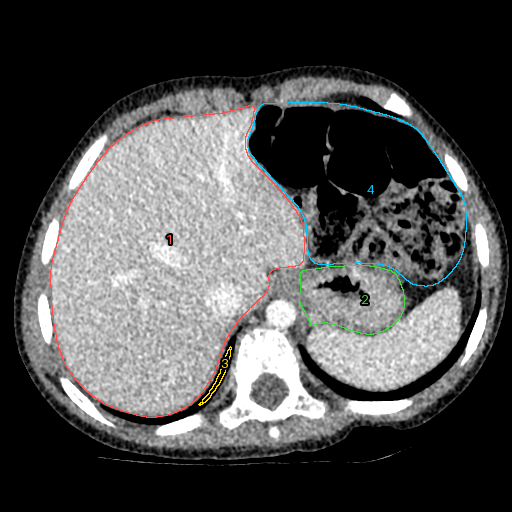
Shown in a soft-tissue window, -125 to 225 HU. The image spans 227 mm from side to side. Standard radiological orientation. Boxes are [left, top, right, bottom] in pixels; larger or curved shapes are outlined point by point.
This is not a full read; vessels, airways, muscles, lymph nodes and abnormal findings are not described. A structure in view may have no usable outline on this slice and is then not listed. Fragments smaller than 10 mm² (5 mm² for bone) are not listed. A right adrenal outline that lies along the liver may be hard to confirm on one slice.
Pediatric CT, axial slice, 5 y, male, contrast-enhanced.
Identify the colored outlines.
1: liver
2: stomach
3: right lung
4: large bowel
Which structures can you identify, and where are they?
| Label | Position |
|---|---|
| Vertebral canal | [249, 374, 289, 409] |
| Right lung | outline 230,346 231,349 227,367 219,384 210,397 205,402 199,405 198,404 209,392 209,390 215,382 220,372 224,357 |
| Esophagus | [271, 270, 299, 297]; area 1.4 cm² |
| Liver | outline 248,105 252,105 254,111 245,137 247,154 299,215 304,236 303,261 269,273 267,291 233,327 211,379 189,405 156,417 136,415 107,405 92,396 73,377 56,340 50,269 66,210 100,157 133,129 158,119 221,113; area 106.0 cm² |
| Spleen | outline 447,286 455,288 460,301 457,341 439,363 403,385 373,391 346,383 321,368 306,348 308,333 320,324 361,336 381,334 395,326 427,297; area 17.6 cm² |
| Stomach | outline 344,265 376,266 397,275 403,289 404,307 395,323 373,334 326,322 310,324 299,302 300,272; area 12.0 cm² |
| Large bowel | outline 288,102 356,106 403,120 422,134 456,185 465,205 463,251 445,278 433,285 416,285 382,264 317,264 310,259 306,225 300,210 256,162 247,147 258,107 263,103; area 54.3 cm² |
| Bone | [38, 294, 52, 343]; [41, 219, 58, 263]; outline 62,378 67,379 74,385 93,404 97,411 112,425 108,425 92,417 76,404 65,391 61,381; outline 104,136 105,141 103,146 90,168 82,180 75,187 70,188 69,183 71,177 81,159 90,147 97,140; outline 194,415 198,415 201,421 199,425 191,430 173,435 160,435 156,432 161,426; outline 255,329 277,329 283,334 295,356 301,386 310,397 323,404 322,416 310,418 293,413 283,419 247,419 230,429 220,422 220,414 230,408 236,399 238,384 234,372 241,341 with a hole 262,371 275,373 283,378 289,388 289,395 274,411 256,404 248,396 251,383; [270, 427, 278, 437]; [348, 400, 411, 414]; [384, 94, 409, 115]; [445, 155, 467, 190]; outline 484,309 486,313 486,322 484,330 476,348 468,359 462,364 461,361 466,352 468,340 480,311; [475, 224, 489, 266] |
| Body surface (skin) | outline 312,65 364,70 402,88 454,140 483,181 510,238 510,297 484,361 462,392 427,421 409,428 361,429 329,447 312,452 240,460 168,459 121,451 89,437 65,420 41,393 21,355 14,328 14,292 20,257 32,220 50,184 96,119 115,102 140,88 188,76 249,76 |